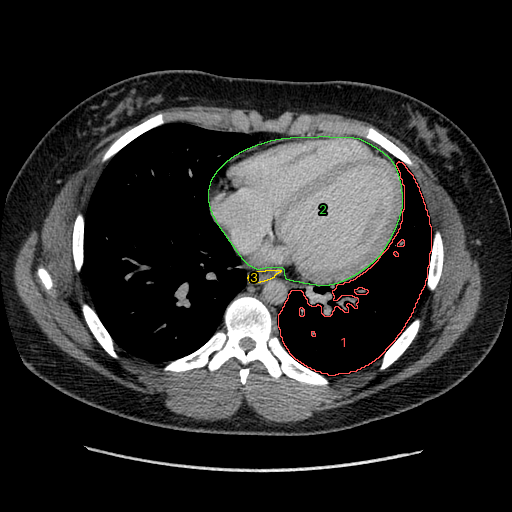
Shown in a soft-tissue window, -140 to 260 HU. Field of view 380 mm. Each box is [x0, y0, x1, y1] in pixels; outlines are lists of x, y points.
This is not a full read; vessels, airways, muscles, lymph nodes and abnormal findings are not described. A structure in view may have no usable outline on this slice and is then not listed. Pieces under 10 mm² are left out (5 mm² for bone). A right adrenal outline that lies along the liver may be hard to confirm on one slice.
Transverse CT slice, girl aged 14, with intravenous and oral contrast.
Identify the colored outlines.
1: left lung
2: heart
3: esophagus
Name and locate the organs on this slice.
Right breast at outline 170,72 194,72 199,83 182,99 137,119 95,143 84,146 66,135 70,116 94,96 127,81; 27.0 cm². The right lung is at outline 167,124 188,124 215,132 246,134 254,140 250,147 230,157 215,172 207,190 207,209 211,220 229,242 235,256 235,264 226,269 242,270 245,284 229,300 217,326 202,345 174,359 151,361 127,351 102,322 84,271 84,229 94,190 112,159 139,136 with a hole 189,167 194,174 191,178 187,174 with a hole 125,255 153,267 135,274 126,283 124,275 135,267 120,259 with a hole 208,271 214,271 219,281 207,280 205,274 with a hole 183,281 190,283 188,296 192,305 189,308 174,305 173,292 with a hole 165,321 168,324 153,334 152,332; 151.5 cm². Heart at outline 318,136 359,138 376,147 395,165 402,192 399,219 381,254 355,275 329,285 286,279 281,267 256,269 248,265 217,224 208,202 212,177 234,155 270,140; 125.4 cm². The spinal canal is at [239, 337, 254, 350]. Esophagus: [247, 270, 281, 283]; 1.8 cm². The left lung is at outline 398,161 413,175 429,216 431,251 425,285 405,326 378,358 349,373 328,375 315,371 289,353 280,336 278,314 291,290 301,290 310,305 321,306 325,316 329,316 335,306 345,312 348,311 347,303 357,307 356,297 342,295 333,300 332,290 337,284 348,282 369,268 398,231 404,208 404,186 396,166 with a hole 359,287 368,291 357,294 354,290; 72.4 cm². Left breast at outline 356,85 402,94 447,119 472,144 487,166 493,180 493,195 476,205 458,201 408,143 372,123 346,114 335,98; 41.3 cm². The bones are at [38, 269, 52, 289]; [72, 216, 83, 269]; outline 85,306 87,306 96,315 109,335 111,340 111,346 115,356 111,355 102,346 90,329 83,311; outline 160,114 162,119 161,123 139,134 111,155 107,157 104,156 112,145 125,133; outline 244,297 254,298 266,308 271,324 267,340 276,338 289,356 322,377 326,381 324,384 301,382 283,371 275,377 259,359 244,363 235,356 229,357 219,367 211,370 209,365 218,349 207,356 207,362 201,367 183,371 166,369 173,362 201,348 218,333 226,335 227,311 236,300 with a hole 245,336 256,342 256,346 247,355 238,345 239,340 with a hole 266,342 282,362 280,367 268,351; [239, 369, 249, 383]; outline 371,128 399,148 407,156 410,163 395,156 384,147 367,137 369,130; outline 416,321 418,323 417,331 410,343 395,360 386,367 382,368 386,352 402,334; [428, 234, 443, 288]. Skin surface: outline 162,70 197,70 230,78 288,82 344,80 373,84 412,96 457,125 483,156 510,217 510,293 497,337 482,361 446,392 401,413 342,431 291,437 194,433 148,425 83,403 33,373 20,354 1,293 1,219 10,187 38,142 76,105 116,82.